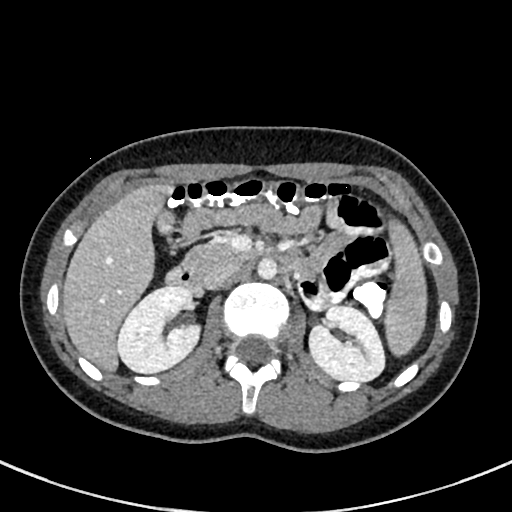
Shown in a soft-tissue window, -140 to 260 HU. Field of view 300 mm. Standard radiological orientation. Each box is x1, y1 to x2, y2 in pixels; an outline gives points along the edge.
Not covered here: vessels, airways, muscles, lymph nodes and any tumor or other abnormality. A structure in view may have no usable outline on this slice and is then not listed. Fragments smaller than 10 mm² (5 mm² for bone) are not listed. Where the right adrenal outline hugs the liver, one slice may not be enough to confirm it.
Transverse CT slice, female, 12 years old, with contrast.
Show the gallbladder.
At x1=156 y1=211 x2=174 y2=236; 1.4 cm².
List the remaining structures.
Liver: outline [154, 184, 172, 187, 151, 224, 150, 236, 155, 252, 153, 271, 115, 330, 113, 346, 117, 364, 113, 372, 107, 372, 78, 352, 67, 331, 62, 307, 66, 275, 77, 246, 96, 219, 130, 193]; 38.1 cm²
Right kidney: outline [171, 285, 187, 288, 193, 296, 195, 306, 193, 309, 179, 311, 165, 324, 162, 333, 165, 336, 179, 324, 194, 323, 200, 327, 199, 336, 192, 350, 177, 364, 156, 373, 139, 373, 127, 366, 118, 355, 118, 335, 128, 314, 144, 297]; 17.6 cm²
Duodenum: outline [209, 241, 221, 242, 239, 251, 263, 248, 285, 250, 298, 247, 302, 251, 302, 259, 298, 270, 290, 275, 282, 270, 277, 260, 272, 256, 260, 257, 246, 265, 217, 267, 205, 276, 203, 280, 204, 289, 200, 296, 196, 296, 185, 285, 165, 282, 166, 274, 184, 258, 190, 249]; 10.7 cm²
Large intestine: outline [245, 177, 286, 179, 295, 182, 345, 182, 352, 183, 354, 190, 352, 193, 338, 194, 306, 205, 298, 215, 286, 213, 269, 202, 227, 207, 179, 206, 172, 209, 166, 205, 171, 190, 179, 184]; x1=348 y1=279 x2=389 y2=321; 19.7 cm²
Small intestine: outline [339, 196, 358, 196, 379, 209, 386, 225, 384, 238, 392, 257, 385, 271, 359, 280, 339, 303, 318, 313, 310, 311, 302, 301, 295, 277, 304, 258, 333, 230, 323, 216, 315, 231, 301, 236, 265, 235, 249, 226, 211, 227, 187, 240, 181, 235, 182, 220, 193, 209, 268, 204, 286, 215, 299, 216, 306, 207]; 35.7 cm²
Left kidney: outline [339, 305, 349, 306, 362, 313, 378, 335, 384, 364, 381, 371, 369, 380, 353, 382, 333, 377, 324, 371, 311, 355, 309, 338, 312, 330, 323, 320, 330, 308]; 15.1 cm²
Spleen: outline [389, 212, 403, 224, 413, 238, 421, 258, 426, 286, 427, 305, 423, 332, 412, 349, 399, 358, 390, 351, 384, 334, 385, 311, 395, 274, 394, 255, 387, 228]; 14.7 cm²
Bones: x1=47 y1=285 x2=58 y2=313; x1=64 y1=230 x2=76 y2=245; x1=79 y1=357 x2=101 y2=379; x1=135 y1=377 x2=158 y2=385; outline [246, 283, 269, 284, 276, 288, 287, 301, 288, 315, 285, 322, 278, 328, 276, 336, 268, 338, 259, 333, 248, 333, 239, 336, 229, 329, 224, 319, 226, 300, 237, 287]; outline [232, 355, 237, 358, 237, 363, 243, 364, 252, 374, 270, 363, 273, 359, 276, 359, 279, 362, 279, 372, 276, 374, 275, 378, 269, 379, 261, 385, 255, 401, 254, 409, 251, 412, 244, 411, 241, 385, 235, 378, 230, 375, 229, 371, 226, 369, 227, 360]; x1=338 y1=381 x2=359 y2=391; x1=394 y1=364 x2=417 y2=386; x1=424 y1=243 x2=441 y2=263; x1=439 y1=302 x2=451 y2=331
Skin surface: outline [216, 126, 311, 126, 373, 138, 407, 158, 431, 182, 456, 215, 477, 267, 479, 313, 475, 335, 467, 357, 450, 386, 426, 411, 405, 426, 374, 441, 326, 453, 293, 451, 248, 437, 207, 443, 169, 441, 122, 429, 93, 416, 71, 400, 41, 365, 22, 321, 20, 277, 30, 239, 46, 210, 81, 173, 123, 146, 169, 132]